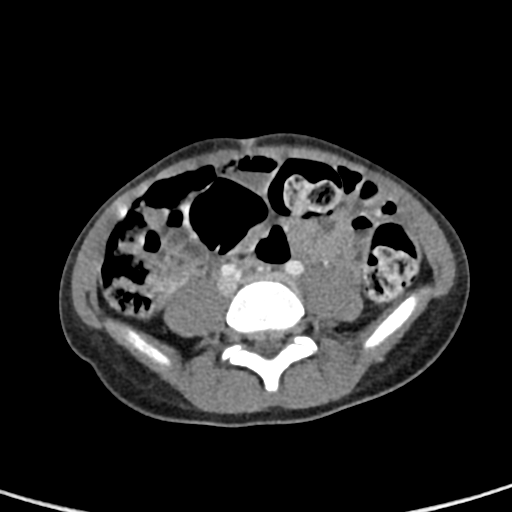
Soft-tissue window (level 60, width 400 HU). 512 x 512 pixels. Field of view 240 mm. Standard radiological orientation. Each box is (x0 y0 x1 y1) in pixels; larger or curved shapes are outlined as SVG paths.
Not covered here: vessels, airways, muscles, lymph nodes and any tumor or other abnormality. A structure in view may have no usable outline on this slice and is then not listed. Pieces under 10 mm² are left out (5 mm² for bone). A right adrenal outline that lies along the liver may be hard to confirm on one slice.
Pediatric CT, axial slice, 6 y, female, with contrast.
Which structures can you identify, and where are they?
| Structure | Location |
|---|---|
| Large intestine | outline M129 208L141 212L148 222L139 239L141 250L189 276L148 320L129 317L114 310L104 299L98 280V267L106 237L114 223Z; outline M288 156L306 157L331 164L341 179V201L331 215L311 219L290 218L287 221L291 258L286 263L278 266L237 264L232 259L234 254L248 250L274 216L264 189Z; outline M360 213H366L376 221L384 219L402 221L421 249L417 278L407 289L386 303L373 301L362 292L363 261L367 241L350 226L352 218Z |
| Small intestine | outline M243 153L284 155L262 189L272 216L248 247L234 251L230 262L223 263L216 275L193 278L188 271L174 267L142 248V237L151 224L140 209L128 204L143 188L166 174Z; outline M338 164L351 167L375 181L397 202L405 215V221L395 217L377 219L365 211L351 216L349 228L365 242L359 281L338 265L312 266L300 262L295 256L288 232L290 220H320L332 216L339 209L345 187Z |
| Bones | outline M129 332H133L136 334L146 344L163 355L167 359V363L158 361L146 352L138 348L129 339Z; outline M298 336H305L311 339L315 344L316 349L309 355L291 362L279 375L277 388L275 390H268L263 378L251 368L244 365L233 364L229 358H222V355L227 348L239 345L243 350L254 353L265 360H272L292 344L294 339Z; outline M258 281L278 282L296 296L303 307V314L292 326L284 329L269 328L244 332L229 325L226 316L234 297L245 286Z; outline M412 296L415 299V304L406 319L377 344L367 347L365 344L367 340L377 328L403 302Z |
| Skin surface | outline M278 132L314 136L349 150L404 180L444 215L463 246L469 270L467 304L454 336L439 357L405 385L365 403L311 421L219 427L163 421L129 408L106 389L71 347L62 329L60 281L76 239L112 195L176 150L208 138L251 137Z |